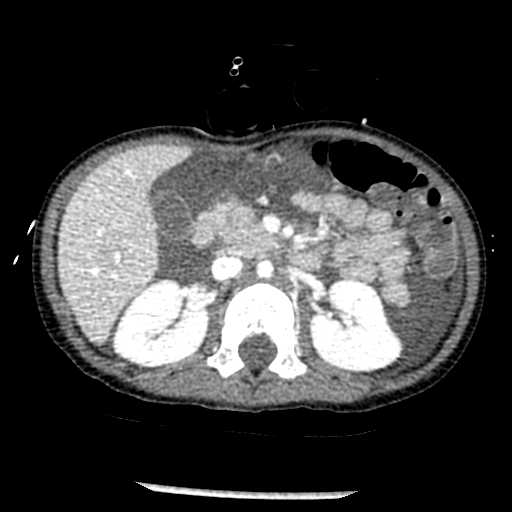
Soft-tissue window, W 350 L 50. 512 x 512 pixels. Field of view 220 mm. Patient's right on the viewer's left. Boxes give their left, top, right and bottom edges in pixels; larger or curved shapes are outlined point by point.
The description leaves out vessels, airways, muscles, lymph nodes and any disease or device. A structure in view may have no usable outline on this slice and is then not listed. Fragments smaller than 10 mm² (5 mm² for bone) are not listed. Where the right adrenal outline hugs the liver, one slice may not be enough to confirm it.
Transverse CT slice, 3 y, boy, with intravenous contrast.
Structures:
| Organ or tissue | Where |
|---|---|
| Liver | outline (151, 144) (188, 146) (192, 154) (153, 181) (148, 207) (156, 240) (157, 267) (121, 309) (104, 343) (96, 345) (83, 332) (62, 292) (57, 263) (62, 218) (74, 192) (95, 168) (126, 150); about 27.3 cm² on this slice |
| Right kidney | outline (161, 280) (177, 284) (183, 310) (192, 305) (205, 308) (208, 324) (201, 344) (193, 353) (166, 365) (147, 367) (120, 356) (113, 348) (113, 339) (117, 324) (129, 304) (144, 289); about 10.9 cm² on this slice |
| Gallbladder | left=151, top=190, right=192, bottom=239; about 3.0 cm² on this slice |
| Duodenum | left=192, top=211, right=213, bottom=246; left=288, top=251, right=320, bottom=269; about 2.0 cm² on this slice |
| Pancreas | outline (232, 197) (241, 200) (254, 210) (260, 222) (277, 238) (279, 242) (274, 248) (248, 256) (234, 255) (225, 249) (214, 230) (212, 211) (221, 200); about 4.9 cm² on this slice |
| Spinal canal | left=239, top=335, right=276, bottom=365 |
| Small intestine | outline (299, 191) (339, 193) (350, 198) (361, 198) (370, 207) (389, 212) (393, 225) (406, 229) (404, 242) (410, 250) (405, 268) (410, 296) (408, 305) (392, 307) (387, 304) (381, 296) (382, 281) (378, 278) (370, 283) (341, 275) (333, 249) (352, 231) (331, 213) (306, 212) (297, 207) (290, 197); about 12.1 cm² on this slice |
| Large intestine | outline (319, 138) (371, 142) (408, 159) (429, 178) (449, 207) (455, 226) (457, 262) (447, 277) (436, 279) (425, 271) (418, 242) (408, 226) (400, 222) (391, 210) (378, 207) (343, 186) (325, 167) (311, 159) (310, 146); about 16.3 cm² on this slice |
| Left kidney | outline (339, 280) (361, 282) (377, 294) (387, 322) (401, 342) (401, 351) (390, 364) (370, 371) (344, 369) (323, 359) (314, 348) (310, 331) (310, 321) (314, 314) (328, 317) (343, 328) (356, 323) (349, 313) (334, 306) (330, 300) (330, 287); about 10.3 cm² on this slice |
| Skeleton | outline (264, 284) (286, 294) (292, 303) (293, 329) (297, 342) (293, 349) (297, 359) (305, 366) (305, 371) (286, 378) (272, 371) (269, 366) (277, 355) (277, 346) (266, 332) (252, 331) (238, 344) (237, 353) (243, 366) (223, 376) (207, 360) (221, 346) (228, 305) (238, 292) (249, 286) |
| Outer skin contour | outline (314, 119) (364, 124) (409, 144) (440, 166) (471, 205) (485, 245) (485, 293) (472, 337) (452, 368) (432, 386) (414, 396) (355, 413) (304, 409) (231, 412) (153, 403) (118, 392) (78, 368) (53, 341) (43, 324) (31, 271) (34, 220) (50, 185) (61, 170) (98, 142) (138, 128) (190, 125) (246, 130) |